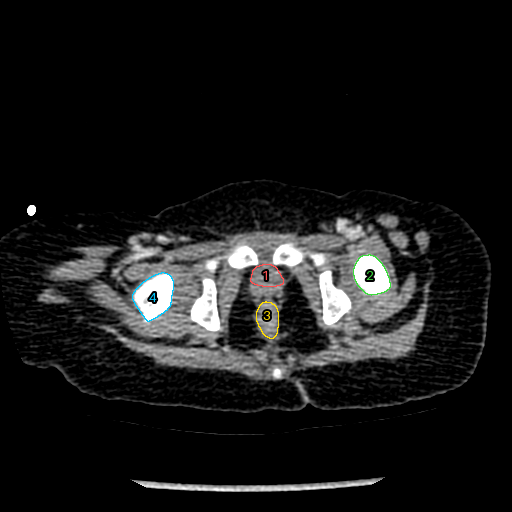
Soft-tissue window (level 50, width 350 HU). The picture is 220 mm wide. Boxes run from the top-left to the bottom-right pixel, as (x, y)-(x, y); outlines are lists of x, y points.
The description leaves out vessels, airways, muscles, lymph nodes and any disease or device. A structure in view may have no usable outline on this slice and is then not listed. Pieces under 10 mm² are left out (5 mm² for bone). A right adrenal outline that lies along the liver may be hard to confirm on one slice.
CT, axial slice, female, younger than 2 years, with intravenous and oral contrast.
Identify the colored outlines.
1: urinary bladder
2: left proximal femur
3: rectum
4: right proximal femur
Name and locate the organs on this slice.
- Right proximal femur: outline (161, 272) (169, 274) (173, 280) (171, 304) (163, 313) (147, 321) (135, 305) (132, 299) (132, 294) (143, 281); 2.7 cm²
- Urinary bladder: outline (262, 264) (271, 264) (275, 266) (283, 278) (283, 283) (276, 286) (262, 286) (252, 283) (250, 281) (252, 270) (256, 266); 1.1 cm²
- Rectum: outline (265, 301) (274, 304) (278, 311) (277, 333) (273, 338) (265, 336) (262, 333) (256, 321) (256, 311) (259, 305); 1.3 cm²
- Left proximal femur: outline (368, 254) (375, 256) (382, 263) (387, 272) (390, 287) (384, 292) (371, 295) (367, 294) (357, 285) (354, 279) (353, 268) (356, 261) (360, 256); 2.1 cm²
- Other bones: outline (207, 278) (213, 281) (216, 291) (215, 306) (217, 310) (217, 316) (219, 319) (219, 328) (215, 331) (208, 330) (191, 318) (191, 309) (196, 300) (202, 296) (204, 292) (203, 281); (207, 261)-(215, 269); (228, 246)-(257, 268); (273, 244)-(302, 265); (312, 255)-(323, 265); outline (325, 271) (330, 272) (332, 285) (336, 289) (341, 290) (347, 296) (350, 302) (349, 309) (332, 324) (325, 323) (323, 319) (323, 300) (319, 282) (320, 275)
- Skin surface: outline (256, 179) (328, 191) (378, 190) (436, 202) (463, 217) (483, 242) (491, 267) (485, 342) (470, 376) (449, 392) (393, 407) (235, 413) (103, 399) (78, 389) (53, 371) (30, 363) (22, 355) (1, 303) (4, 299) (0, 271) (1, 233) (35, 215) (155, 211) (226, 184)